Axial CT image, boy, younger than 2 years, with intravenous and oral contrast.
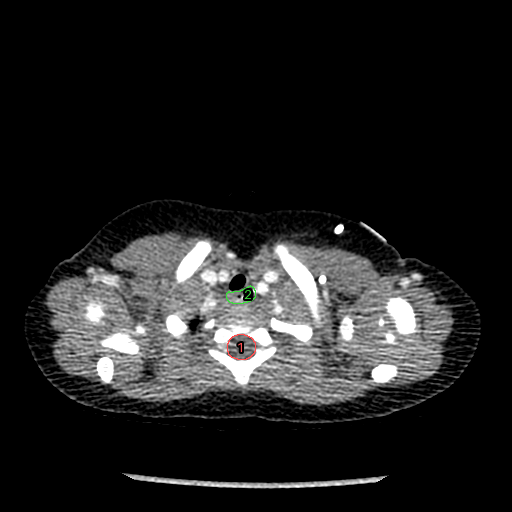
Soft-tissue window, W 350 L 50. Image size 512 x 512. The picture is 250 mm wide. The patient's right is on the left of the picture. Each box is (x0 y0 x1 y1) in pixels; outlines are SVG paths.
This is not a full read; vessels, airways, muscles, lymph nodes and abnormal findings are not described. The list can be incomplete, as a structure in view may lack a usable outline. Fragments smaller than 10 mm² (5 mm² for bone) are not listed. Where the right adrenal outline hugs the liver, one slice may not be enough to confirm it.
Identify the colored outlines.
1: vertebral canal
2: esophagus
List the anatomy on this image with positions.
| Label | Position |
|---|---|
| Vertebral canal | outline M237 334L247 335L251 337L255 342L254 353L246 359H237L231 357L228 354L227 343L232 336Z |
| Esophagus | (226 285 255 303) |
| Bone | (86 304 103 321); (97 357 113 382); outline M118 333L126 334L136 344L138 347L136 353L132 354L122 352L111 347H106L102 345V342L104 340Z; (137 326 143 333); (166 315 186 336); outline M202 241L209 244V251L202 262L189 277L182 281H178L176 276L178 266L186 255L195 247L197 243Z; outline M271 347L275 348L273 354L255 367L249 375L248 380L243 384L238 382L232 372L225 365L214 358L209 352L210 350H216L221 353H224L237 361L248 360L256 354V350H264Z; outline M230 325L242 327L250 326L255 330L258 328H264L269 335L271 342L267 345H262L252 337L240 332L236 333L229 338L227 340L228 342H217L214 339L216 331L220 328L230 331L232 329L231 327H229Z; outline M272 318L279 320L281 322L290 323L294 325H306L311 329V336L306 341H302L291 333L278 331L274 329L270 324Z; outline M278 246H283L287 250V252L299 261L311 274L315 283L317 296L316 298L318 300L316 304V313L318 316L317 318L314 316L304 294L283 266L282 261L276 251Z; (341 317 353 339); (372 364 396 382); outline M391 298H401L407 302L411 307L415 319L414 331L406 334L398 331L395 320L386 307Z; (386 334 394 343) |
| Body surface (skin) | outline M158 199H179L254 211L312 209L361 222L402 253L435 266L465 289L480 317V334L473 356L459 377L437 395L396 413L355 421L282 423L249 418L165 419L102 411L82 405L54 387L34 360L24 328L28 306L53 270L105 224L138 204Z |